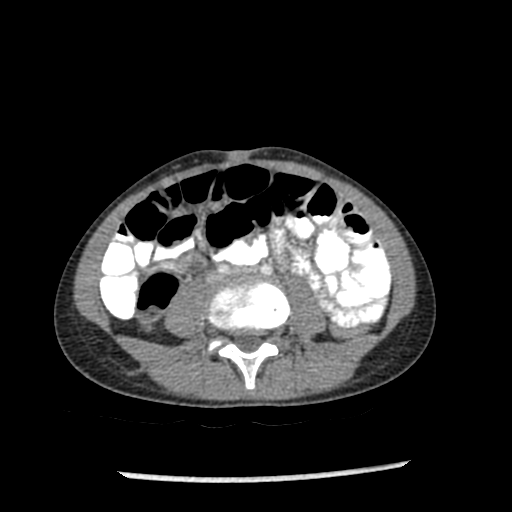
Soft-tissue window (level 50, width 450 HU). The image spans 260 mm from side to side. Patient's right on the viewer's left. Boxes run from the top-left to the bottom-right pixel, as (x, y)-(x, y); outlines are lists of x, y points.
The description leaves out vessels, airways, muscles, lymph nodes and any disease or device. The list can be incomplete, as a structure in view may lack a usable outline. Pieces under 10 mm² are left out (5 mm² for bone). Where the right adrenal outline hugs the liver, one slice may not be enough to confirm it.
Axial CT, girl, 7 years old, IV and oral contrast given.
Outlined structures:
Small intestine at outline (244, 160) (282, 166) (320, 178) (348, 196) (363, 211) (385, 250) (391, 276) (387, 307) (375, 323) (340, 327) (324, 313) (307, 279) (284, 274) (272, 262) (258, 265) (222, 262) (188, 275) (182, 279) (179, 292) (167, 310) (153, 321) (142, 322) (136, 317) (120, 319) (108, 310) (99, 289) (103, 274) (101, 263) (126, 211) (144, 195) (182, 176) (210, 166). Large intestine at (142, 324)-(151, 331); outline (329, 324) (334, 324) (340, 330) (351, 330) (359, 326) (367, 326) (368, 329) (364, 333) (354, 337) (337, 339) (331, 335) (328, 329). The bones are at outline (261, 282) (275, 286) (285, 296) (290, 312) (283, 323) (270, 328) (223, 327) (210, 320) (212, 303) (217, 294) (227, 288) (233, 290) (240, 287) (247, 291) (250, 286); outline (230, 343) (235, 345) (239, 350) (244, 353) (254, 352) (263, 343) (273, 344) (278, 350) (278, 352) (275, 355) (269, 355) (262, 360) (255, 373) (254, 387) (251, 389) (246, 387) (244, 375) (238, 365) (229, 357) (221, 356) (218, 352). Skin surface at outline (272, 147) (302, 152) (353, 179) (380, 199) (413, 238) (429, 271) (435, 297) (431, 336) (415, 362) (394, 379) (369, 391) (324, 403) (286, 407) (200, 408) (157, 403) (110, 391) (81, 374) (67, 359) (58, 342) (54, 304) (64, 268) (95, 219) (135, 183) (176, 158) (205, 150) (245, 151).